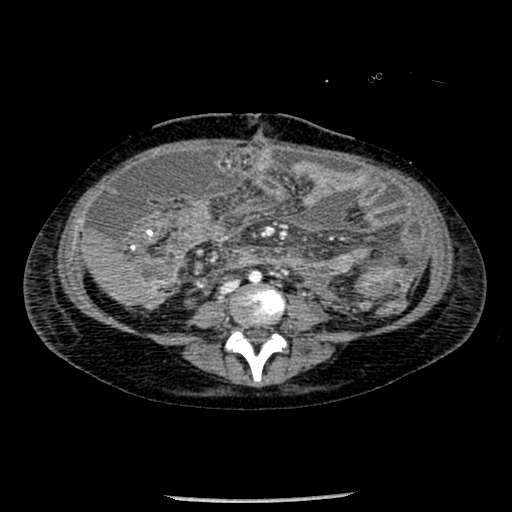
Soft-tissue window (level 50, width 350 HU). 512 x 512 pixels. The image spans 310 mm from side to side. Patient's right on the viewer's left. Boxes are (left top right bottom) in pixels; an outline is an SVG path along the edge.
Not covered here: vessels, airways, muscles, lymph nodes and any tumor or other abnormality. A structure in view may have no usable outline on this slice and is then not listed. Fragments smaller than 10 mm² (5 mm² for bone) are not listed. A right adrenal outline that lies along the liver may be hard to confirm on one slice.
Axial CT image, female, 8 years old, IV contrast given.
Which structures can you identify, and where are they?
Right kidney: (184 298 195 308)
Skeleton: outline M235 332L241 333L243 338L251 346L253 354L255 356H257L260 353L264 344L270 340L274 334L280 336L285 342V345L281 348L280 351L272 352L268 356L262 366L260 378L258 381L254 379L250 364L246 358L241 353L235 352L226 347L229 338Z; (252 290 283 314)
Outer skin contour: outline M213 112L281 113L303 118L389 150L422 172L460 215L483 259L485 302L479 321L467 339L437 361L373 391L310 407L255 411L187 407L144 399L96 379L55 354L30 323L23 295L26 260L41 227L73 184L104 153L166 120Z